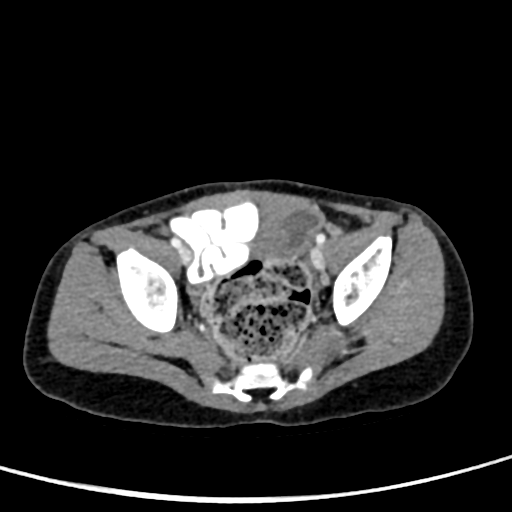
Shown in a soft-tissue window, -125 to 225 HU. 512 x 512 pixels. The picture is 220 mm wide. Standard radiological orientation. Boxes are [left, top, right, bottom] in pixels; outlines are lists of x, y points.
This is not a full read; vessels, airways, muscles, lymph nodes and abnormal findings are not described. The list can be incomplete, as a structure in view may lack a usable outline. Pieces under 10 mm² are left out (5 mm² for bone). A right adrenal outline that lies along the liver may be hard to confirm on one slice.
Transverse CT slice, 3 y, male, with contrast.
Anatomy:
[{"structure": "small intestine", "location": ["outline 247,201 255,204 259,213 257,232 248,244 248,259 223,274 215,273 208,280 190,283 187,270 193,261 194,253 171,230 171,218 189,216 196,210 222,209"]},
{"structure": "large intestine", "location": ["outline 255,257 292,260 305,266 312,281 312,303 309,305 290,298 246,299 237,303 214,328 209,323 206,313 206,296 209,289 218,280"]},
{"structure": "rectum", "location": ["outline 268,300 298,302 309,309 310,318 307,325 286,353 281,357 267,360 241,359 227,353 218,339 218,332 226,318 242,303"]},
{"structure": "urinary bladder", "location": ["[261, 204, 323, 257]"]},
{"structure": "bones", "location": ["outline 130,248 163,268 173,281 177,295 176,315 173,326 168,331 161,332 145,326 136,318 124,298 118,274 117,257", "outline 258,364 273,365 275,367 276,374 282,380 286,380 290,384 295,384 301,374 308,368 311,371 311,375 305,381 305,387 303,389 294,387 287,390 277,399 271,397 278,388 275,385 243,388 241,391 250,397 247,401 242,401 231,393 214,392 213,389 216,382 218,381 224,383 237,378 243,374 245,367", "outline 380,236 389,237 391,240 390,263 383,285 371,303 355,319 347,324 341,324 333,306 335,281 345,267"]},
{"structure": "skin surface", "location": ["outline 254,179 294,180 390,198 423,211 443,230 465,269 472,299 473,327 465,356 438,392 400,409 307,426 182,429 118,421 85,413 52,399 32,383 23,360 28,317 40,278 64,243 91,224 152,198 204,183"]}]